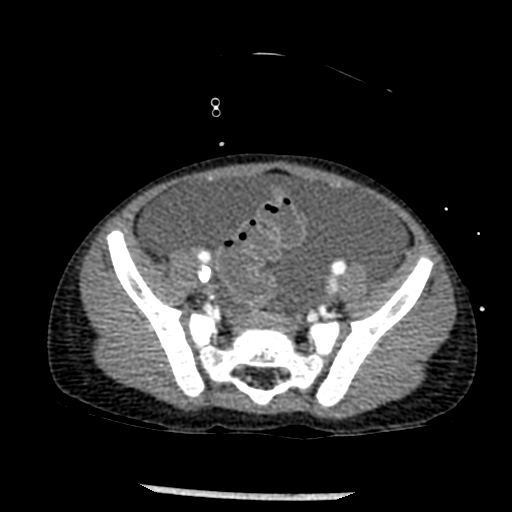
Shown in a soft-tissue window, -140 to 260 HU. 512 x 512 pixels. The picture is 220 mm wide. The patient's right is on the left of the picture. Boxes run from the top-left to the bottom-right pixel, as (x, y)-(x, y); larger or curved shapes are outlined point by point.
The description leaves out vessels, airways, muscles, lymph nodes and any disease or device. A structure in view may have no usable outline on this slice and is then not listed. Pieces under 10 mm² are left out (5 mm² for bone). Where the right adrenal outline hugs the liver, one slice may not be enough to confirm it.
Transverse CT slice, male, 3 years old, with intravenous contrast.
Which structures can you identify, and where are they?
Large intestine: outline (273, 185) (280, 186) (291, 197) (303, 222) (304, 238) (297, 246) (282, 247) (281, 258) (268, 265) (276, 280) (274, 295) (264, 303) (242, 305) (234, 300) (217, 275) (215, 252) (224, 239) (232, 236) (264, 201) (272, 197). Skeleton at outline (115, 230) (122, 233) (130, 257) (151, 292) (162, 303) (181, 312) (178, 320) (203, 383) (202, 390) (195, 396) (185, 393) (176, 381) (155, 330) (116, 275) (107, 239) (107, 236); outline (194, 313) (214, 319) (215, 332) (211, 333) (206, 344) (220, 351) (231, 350) (236, 339) (247, 330) (273, 330) (291, 342) (296, 354) (307, 358) (317, 353) (310, 333) (314, 324) (336, 322) (338, 334) (331, 350) (327, 354) (318, 355) (322, 365) (308, 386) (301, 388) (292, 385) (260, 404) (232, 381) (217, 381) (210, 376) (200, 357) (201, 348) (190, 332) (190, 318) with a hole (238, 363) (283, 366) (291, 372) (292, 377) (272, 390) (254, 389) (229, 375) (229, 371); outline (422, 257) (428, 259) (432, 265) (415, 303) (379, 337) (359, 365) (343, 395) (332, 405) (325, 406) (320, 403) (316, 395) (328, 376) (342, 344) (352, 331) (351, 323) (375, 313) (401, 287). Outer skin contour at outline (238, 153) (303, 155) (348, 166) (388, 188) (426, 225) (461, 277) (471, 299) (476, 324) (477, 357) (473, 378) (466, 393) (451, 409) (416, 427) (363, 435) (340, 436) (297, 428) (264, 433) (180, 433) (107, 413) (61, 390) (48, 363) (48, 319) (60, 278) (80, 243) (115, 206) (156, 178) (195, 162).